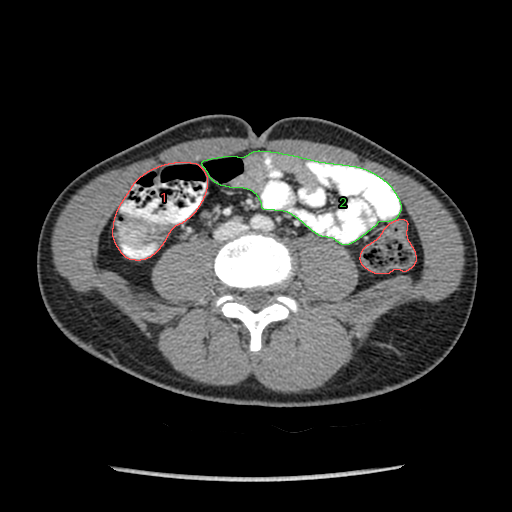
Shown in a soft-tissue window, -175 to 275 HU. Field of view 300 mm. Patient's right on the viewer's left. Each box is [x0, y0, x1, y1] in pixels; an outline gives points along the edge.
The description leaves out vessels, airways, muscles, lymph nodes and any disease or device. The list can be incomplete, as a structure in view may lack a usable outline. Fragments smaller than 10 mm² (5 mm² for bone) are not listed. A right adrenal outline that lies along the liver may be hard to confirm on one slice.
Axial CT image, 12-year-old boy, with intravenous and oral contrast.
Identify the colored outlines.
1: large intestine
2: small intestine
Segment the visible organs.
[{"structure": "small intestine", "location": ["outline 258,150 366,169 392,187 399,198 401,210 395,219 379,221 355,241 341,244 331,237 318,235 286,211 263,209 256,194 249,189 214,182 201,164 211,158 243,157"], "area": "36.0 cm²"},
{"structure": "large intestine", "location": ["outline 174,162 196,163 204,170 207,188 203,200 189,218 170,231 154,254 145,259 129,259 120,252 112,236 116,211 140,176 153,168", "[359, 219, 416, 273]"], "area": "28.3 cm²"},
{"structure": "bones", "location": ["outline 251,234 270,237 286,248 291,268 285,279 264,286 242,288 230,286 218,277 214,264 220,250 226,244", "outline 227,295 231,296 232,298 226,300 224,302 225,304 228,302 235,302 244,305 254,314 257,314 264,308 275,303 284,306 285,304 277,299 280,296 288,297 293,300 295,302 296,309 294,311 289,307 287,309 288,314 286,317 269,322 261,332 260,348 257,351 252,351 250,349 250,331 245,324 237,317 228,317 224,315 222,311 224,304 222,302 217,305 217,301 223,296"]},
{"structure": "skin surface", "location": ["outline 213,114 234,116 258,130 286,118 300,116 334,122 398,156 427,176 452,200 473,236 477,280 471,310 459,338 431,370 397,389 344,403 306,407 238,405 181,395 143,381 89,354 61,331 42,299 36,264 42,225 55,200 77,177 99,162 171,126"]}]